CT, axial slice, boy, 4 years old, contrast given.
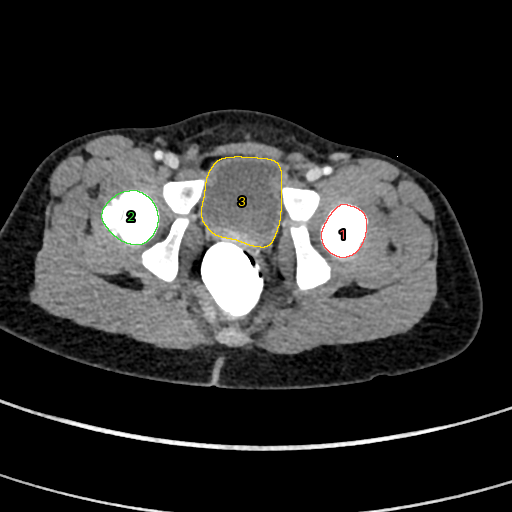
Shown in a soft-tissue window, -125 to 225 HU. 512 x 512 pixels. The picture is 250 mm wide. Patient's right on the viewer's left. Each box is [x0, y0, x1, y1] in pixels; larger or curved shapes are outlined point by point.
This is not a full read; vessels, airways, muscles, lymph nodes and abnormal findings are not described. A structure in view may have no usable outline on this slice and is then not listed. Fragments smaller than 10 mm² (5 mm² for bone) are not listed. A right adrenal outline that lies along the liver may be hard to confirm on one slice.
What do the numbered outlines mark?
1: head of the left femur
2: head of the right femur
3: bladder
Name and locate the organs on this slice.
| Organ or tissue | Where |
|---|---|
| Head of the right femur | outline 129,190 137,190 148,196 157,210 157,227 153,235 142,244 130,244 121,241 108,230 101,218 102,209 106,203 116,194; area 5.8 cm² |
| Rectum | outline 218,240 228,240 250,247 264,274 262,294 253,309 243,317 223,310 211,296 200,277 202,258 207,248; area 8.9 cm² |
| Bladder | outline 234,156 267,158 277,162 280,167 280,220 275,236 267,246 253,246 215,235 202,221 201,206 208,172 217,160; area 14.9 cm² |
| Head of the left femur | outline 340,204 347,204 358,208 364,213 366,218 366,232 361,246 355,253 346,257 339,257 330,253 324,247 321,239 321,231 324,223 331,212; area 4.6 cm² |
| Remaining bones | outline 189,180 200,180 203,186 197,201 183,216 187,221 187,225 181,237 177,253 177,271 175,276 168,281 148,269 142,261 142,255 154,245 162,242 168,236 174,222 180,217 166,202 164,187 170,182; outline 285,188 309,190 314,192 318,196 319,200 317,206 308,219 300,221 293,219 290,216 284,204 282,194; outline 300,226 303,226 306,229 310,245 322,257 329,267 329,277 324,282 307,289 301,288 297,281 298,262 291,233 293,228 |
| Body surface (skin) | outline 224,109 253,110 284,118 330,140 393,158 430,180 444,195 457,218 479,279 481,320 466,348 433,367 382,377 348,388 245,393 172,387 117,377 58,359 1,333 1,221 39,164 62,144 85,134 115,128 159,126 |